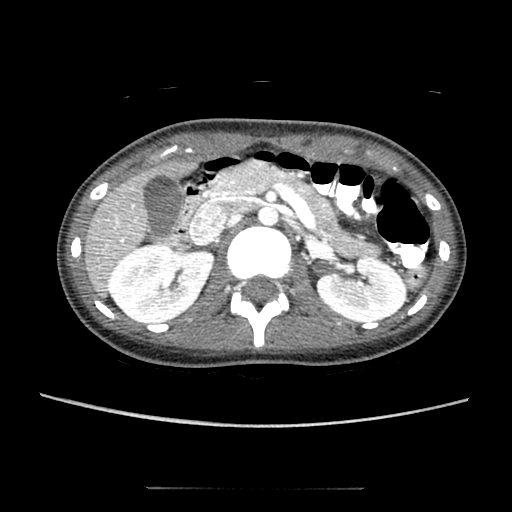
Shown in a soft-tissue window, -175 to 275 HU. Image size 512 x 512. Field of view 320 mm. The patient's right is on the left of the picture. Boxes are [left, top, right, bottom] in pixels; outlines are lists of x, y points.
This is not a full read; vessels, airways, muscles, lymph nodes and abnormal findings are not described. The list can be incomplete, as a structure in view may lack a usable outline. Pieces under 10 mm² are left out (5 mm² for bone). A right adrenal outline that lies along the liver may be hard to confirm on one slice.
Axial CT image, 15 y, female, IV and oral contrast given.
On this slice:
Spinal canal: outline 259,275 270,278 274,282 273,291 268,296 262,299 258,299 251,295 245,286 246,280. Liver: outline 182,160 191,160 194,163 185,174 174,177 154,173 142,184 140,195 145,216 143,234 140,240 115,262 106,280 105,295 99,295 90,282 85,264 86,236 96,208 114,189 134,175 158,164. Gallbladder at outline 155,175 163,175 174,179 178,183 182,195 179,217 170,235 165,239 157,239 150,233 142,196 142,190 146,182. The stomach is at outline 201,171 216,173 217,177 196,199 192,201 186,201 184,187 188,182 196,181. Pancreas: outline 250,159 278,168 321,195 331,206 340,227 357,240 379,246 381,248 379,254 362,253 350,258 337,252 318,234 317,223 308,202 286,183 275,182 263,191 250,195 208,193 221,172. Duodenum: outline 196,201 198,201 197,205 188,224 189,240 196,247 188,250 177,250 159,243 169,240 174,235 182,217 184,204 191,204. The large intestine is at outline 257,149 279,149 309,160 365,166 405,184 427,214 431,227 429,269 418,290 414,292 408,287 403,263 383,243 375,229 370,224 349,220 337,204 314,187 305,175 250,156 221,170 207,169 202,165 210,158. The right kidney is at outline 148,245 177,253 205,251 214,257 207,278 192,304 175,317 156,323 130,317 114,300 107,284 112,270 122,258. Left kidney: outline 363,255 379,258 392,267 401,277 406,289 406,298 397,311 370,321 357,321 342,315 321,299 316,288 318,279 325,274 334,274 351,282 364,284 368,278 356,267 357,259. Bones at [71, 238, 81, 256]; [90, 183, 107, 199]; [96, 301, 113, 317]; [148, 323, 167, 332]; [165, 147, 175, 153]; outline 253,226 271,228 282,234 286,239 289,247 289,268 283,275 269,277 257,274 242,279 234,275 230,270 227,260 228,251 236,239; outline 235,292 238,292 241,297 245,301 249,302 258,312 267,303 275,300 280,293 283,293 287,299 287,308 275,315 267,323 263,334 263,343 260,346 256,346 254,343 253,330 248,320 231,310 230,305 232,296; [364, 321, 376, 328]; [408, 296, 426, 313]; [426, 194, 439, 209]; [439, 242, 449, 259]. The skin surface is at outline 202,118 313,120 346,124 380,134 415,156 448,192 459,214 465,237 463,277 438,320 418,339 397,351 360,363 331,366 256,363 229,367 170,367 128,357 95,335 72,309 58,273 56,247 66,209 82,183 123,147 164,126.